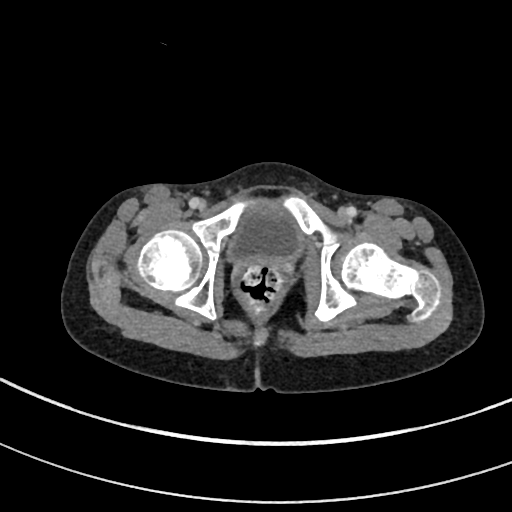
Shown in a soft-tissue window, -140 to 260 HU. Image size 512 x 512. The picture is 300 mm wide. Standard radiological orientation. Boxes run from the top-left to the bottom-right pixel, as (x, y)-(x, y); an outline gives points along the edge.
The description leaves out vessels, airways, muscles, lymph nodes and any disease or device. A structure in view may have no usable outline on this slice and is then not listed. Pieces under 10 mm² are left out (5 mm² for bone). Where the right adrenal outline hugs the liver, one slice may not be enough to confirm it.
Pediatric CT, axial slice, 9 y, girl, contrast given.
Structures:
- Urinary bladder: outline (260, 198) (279, 202) (295, 220) (303, 238) (303, 251) (298, 258) (282, 261) (262, 257) (243, 257) (228, 261) (226, 256) (228, 247) (247, 204); about 12.5 cm² on this slice
- Rectum: outline (258, 262) (273, 264) (280, 268) (284, 275) (284, 282) (279, 296) (273, 305) (262, 313) (256, 313) (248, 308) (240, 299) (234, 286) (234, 281) (238, 272) (245, 266); about 6.7 cm² on this slice
- Right femoral head: outline (164, 230) (177, 230) (187, 234) (197, 244) (201, 254) (201, 267) (196, 280) (188, 287) (178, 291) (167, 291) (152, 286) (140, 275) (137, 268) (137, 260) (142, 248) (152, 236); about 10.8 cm² on this slice
- Left proximal femur: outline (363, 242) (375, 244) (394, 262) (415, 270) (426, 270) (437, 279) (441, 287) (441, 296) (438, 306) (428, 317) (421, 321) (409, 318) (412, 310) (419, 305) (412, 294) (390, 298) (353, 289) (344, 284) (341, 277) (344, 259) (355, 245); about 14.1 cm² on this slice
- Other bones: outline (238, 203) (243, 204) (243, 208) (235, 227) (219, 242) (213, 277) (213, 310) (215, 316) (212, 319) (178, 305) (176, 300) (186, 293) (190, 286) (198, 286) (208, 269) (209, 249) (203, 244) (194, 231) (193, 226); outline (290, 198) (298, 198) (305, 202) (334, 237) (337, 246) (330, 257) (329, 268) (332, 276) (341, 288) (355, 301) (352, 306) (326, 321) (321, 320) (316, 315) (322, 291) (321, 272) (324, 236) (319, 230) (307, 233) (301, 228) (295, 216) (285, 205) (285, 202)
- Outer skin contour: outline (259, 162) (290, 164) (339, 188) (361, 194) (405, 198) (437, 214) (462, 243) (479, 281) (484, 319) (474, 342) (435, 369) (382, 385) (328, 393) (234, 393) (176, 385) (128, 371) (85, 350) (70, 336) (60, 307) (64, 277) (79, 237) (109, 199) (135, 186) (203, 182)